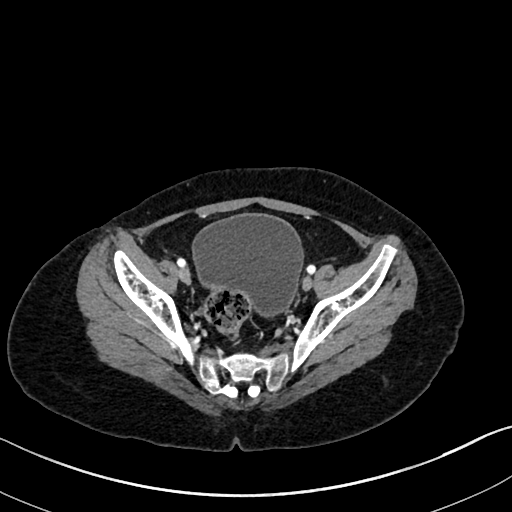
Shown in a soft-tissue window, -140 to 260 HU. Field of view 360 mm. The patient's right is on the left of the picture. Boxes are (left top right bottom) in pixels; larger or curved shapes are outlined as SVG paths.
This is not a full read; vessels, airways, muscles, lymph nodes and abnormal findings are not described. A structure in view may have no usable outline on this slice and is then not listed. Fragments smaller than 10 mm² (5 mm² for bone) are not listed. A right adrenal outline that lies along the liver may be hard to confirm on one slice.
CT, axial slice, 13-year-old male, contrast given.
Anatomy:
[{"structure": "urinary bladder", "location": ["outline M246 213L266 214L285 220L294 228L301 243V268L291 303L276 315L260 314L241 291L203 286L196 272L192 242L197 234L208 225Z"]},
{"structure": "rectum", "location": ["(204 289 252 340)"]},
{"structure": "skeleton", "location": ["outline M119 250L128 257L149 281L173 300L181 330L191 349L193 357L191 362L178 346L173 347L171 345L149 316L124 291L114 265V255Z", "outline M201 356H207L209 358L210 364L213 367L218 386L220 388H223L226 385L234 387L237 390V394L235 397H230L221 392L213 393L209 386L207 385V382L205 380L200 379L202 373L200 367Z", "outline M238 354L252 355L263 360H269L281 354H286V359L289 363V370L283 383L276 390H269L266 384L268 370L265 367L254 371L250 379L234 380L230 371L220 363V360H224Z", "(248 386 259 397)", "outline M385 244L396 251L378 288L365 302L347 313L305 359L292 370L296 342L316 304L353 285L370 268Z"]},
{"structure": "outer skin contour", "location": ["outline M282 166L326 170L371 192L413 221L430 238L455 276L463 299V321L457 343L429 386L406 409L365 433L325 445L267 451H199L163 447L95 431L50 411L23 391L8 362V331L24 290L50 258L78 236L191 176L229 168Z"]}]